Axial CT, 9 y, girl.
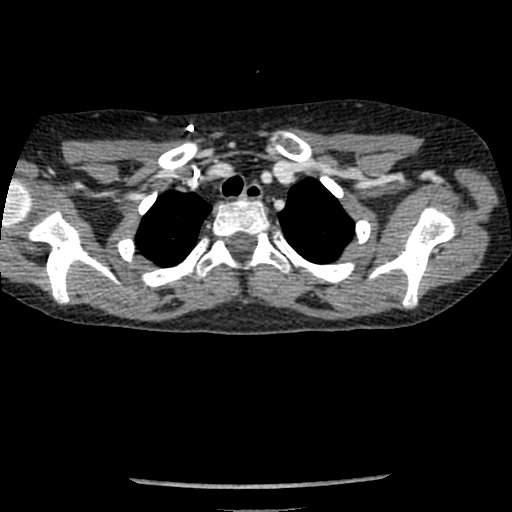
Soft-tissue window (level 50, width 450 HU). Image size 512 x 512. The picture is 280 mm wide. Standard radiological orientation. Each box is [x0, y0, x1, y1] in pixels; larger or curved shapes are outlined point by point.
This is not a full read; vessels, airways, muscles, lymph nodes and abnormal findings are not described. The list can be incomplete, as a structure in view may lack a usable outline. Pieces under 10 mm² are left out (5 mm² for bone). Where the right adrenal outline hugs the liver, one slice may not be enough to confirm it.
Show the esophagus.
At [239, 183, 263, 199].
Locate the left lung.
Outline 307,178 316,180 337,201 344,214 353,223 349,240 330,261 312,261 299,253 288,242 280,222 280,213 286,207 291,188; 12.6 cm².
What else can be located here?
- Right lung: outline 167,192 196,194 210,207 201,221 193,246 180,261 172,265 162,265 147,257 136,240 142,220 158,198; 11.1 cm²
- Spinal canal: [228, 232, 254, 258]
- Bones: [3, 182, 30, 225]; outline 57,211 76,230 81,248 91,258 107,268 117,283 88,263 77,259 69,265 66,272 65,290 68,300 65,302 61,301 53,295 46,270 47,261 53,247 46,241 31,239 29,233 34,227; [118, 239, 133, 261]; [138, 192, 156, 214]; outline 204,239 207,240 205,249 196,260 190,272 170,282 157,286 148,285 144,281 143,275 148,272 152,272 158,269 173,268 182,263 195,247; outline 185,143 195,145 196,151 193,156 181,166 176,167 171,171 165,170 159,164 159,158 167,151; outline 218,240 223,242 224,246 235,263 235,266 231,266 225,262 221,262 209,269 204,275 199,275 196,267 198,263 211,250 213,245; outline 238,200 250,203 259,202 261,204 268,224 261,231 267,236 272,247 287,261 289,269 286,272 281,271 270,263 260,262 255,265 250,264 258,244 258,232 250,233 242,229 238,229 228,235 218,235 214,232 214,223 220,205; [271, 132, 311, 164]; outline 278,232 287,244 299,256 312,264 336,265 342,263 351,263 353,265 353,268 346,277 337,282 331,282 318,277 309,271 307,268 300,265 295,265 278,247 274,237; [320, 176, 343, 197]; [356, 220, 370, 243]; outline 426,208 433,208 444,214 453,225 453,235 431,249 426,268 419,281 416,294 417,300 414,304 406,306 403,300 407,292 408,280 407,275 401,268 391,269 372,278 370,275 378,267 396,259 405,250 407,240
- Skin surface: outline 334,99 371,100 449,116 470,127 485,144 510,213 510,260 445,311 425,321 391,329 259,335 165,332 57,319 1,289 1,209 22,152 35,127 47,116 100,109 187,114